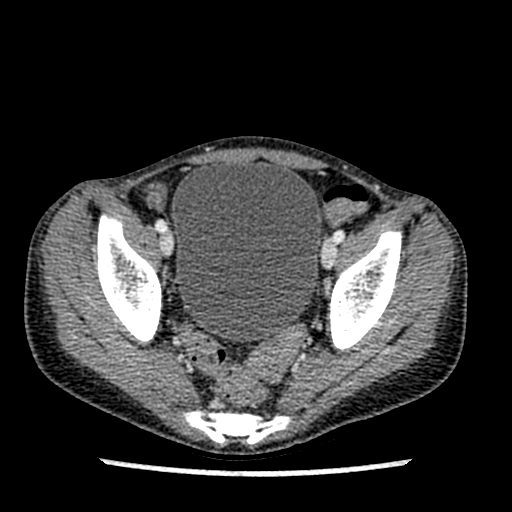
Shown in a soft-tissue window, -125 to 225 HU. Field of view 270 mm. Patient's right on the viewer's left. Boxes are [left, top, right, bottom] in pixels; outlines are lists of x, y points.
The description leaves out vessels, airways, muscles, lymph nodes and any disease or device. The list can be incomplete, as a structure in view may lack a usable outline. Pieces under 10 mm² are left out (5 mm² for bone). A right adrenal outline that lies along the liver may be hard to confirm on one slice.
Pediatric CT, axial slice, male, 12 years old, IV contrast given.
Outlined structures:
Small intestine: outline 150,182 162,182 167,186 165,209 163,212 159,212 152,209 144,199 143,189; about 1.7 cm² on this slice
Large intestine: outline 182,322 189,322 197,326 226,348 228,354 227,361 214,376 205,375 192,363 179,332 179,325; outline 293,324 301,324 304,326 304,341 296,357 281,379 275,385 270,386 257,373 244,365 244,357 257,346; outline 343,181 354,182 367,187 371,191 371,205 362,213 343,224 332,228 326,222 322,211 320,190 327,184; about 15.7 cm² on this slice
Urinary bladder: outline 232,162 267,163 294,172 313,190 320,212 315,278 305,307 276,332 253,340 226,339 202,327 184,305 176,273 173,199 178,186 197,168; about 62.1 cm² on this slice
Rectum: outline 228,365 242,367 253,374 267,388 269,392 268,397 263,402 252,406 236,405 218,397 213,391 213,384 219,372; about 4.8 cm² on this slice
Skeleton: outline 103,215 121,224 124,239 151,266 159,282 161,297 158,323 147,341 138,339 128,330 103,292 97,268 98,229; outline 191,412 200,412 200,417 205,422 214,423 216,420 209,415 218,413 239,415 249,414 257,416 260,418 256,421 258,424 270,422 277,416 287,417 288,421 282,429 270,432 251,444 247,441 249,437 248,435 231,435 226,433 222,434 224,440 222,442 217,442 203,430 190,424 186,415; outline 389,231 398,232 401,236 399,261 390,298 378,322 353,345 341,349 334,344 330,329 330,303 334,286 341,274 367,255 376,246 380,236
Outer skin contour: outline 233,136 268,136 317,148 392,186 427,198 446,215 459,234 465,251 467,314 459,359 436,389 407,405 301,445 255,457 222,457 180,445 112,417 66,393 40,370 26,338 23,301 28,249 45,211 81,182 124,174 192,146